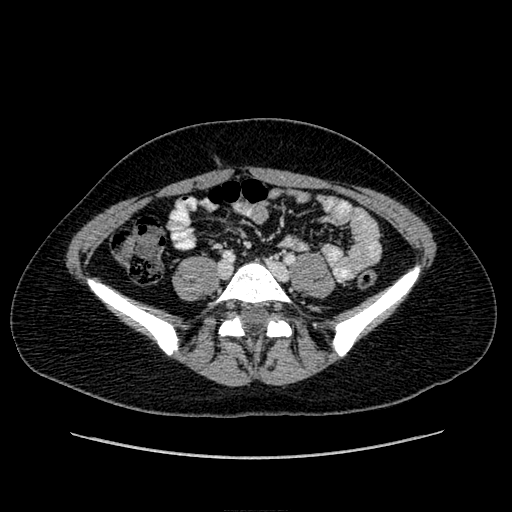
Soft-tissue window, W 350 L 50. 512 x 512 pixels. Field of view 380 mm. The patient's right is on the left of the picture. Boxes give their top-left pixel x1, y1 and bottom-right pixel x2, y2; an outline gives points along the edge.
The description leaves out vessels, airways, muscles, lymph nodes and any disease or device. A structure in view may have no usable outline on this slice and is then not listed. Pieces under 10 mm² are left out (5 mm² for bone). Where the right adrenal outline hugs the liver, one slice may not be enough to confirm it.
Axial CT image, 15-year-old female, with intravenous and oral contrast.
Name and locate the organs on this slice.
Large intestine: outline [145, 213, 152, 213, 162, 221, 166, 241, 160, 255, 164, 266, 161, 279, 151, 285, 141, 286, 112, 258, 109, 250, 109, 238, 117, 229, 129, 226]; outline [367, 268, 371, 268, 375, 272, 375, 280, 371, 286, 365, 289, 359, 289, 357, 287, 358, 279, 363, 271]. The small intestine is at outline [247, 178, 256, 178, 268, 187, 289, 187, 334, 195, 364, 208, 379, 228, 381, 257, 349, 281, 338, 282, 321, 248, 327, 242, 346, 255, 352, 245, 350, 229, 345, 225, 322, 223, 320, 220, 326, 211, 318, 200, 299, 203, 288, 198, 269, 200, 268, 215, 263, 224, 237, 213, 229, 203, 213, 210, 198, 205, 189, 215, 199, 240, 190, 249, 178, 250, 166, 226, 174, 201, 187, 194, 200, 199, 211, 187, 225, 180]. The bones are at outline [90, 280, 97, 284, 104, 285, 132, 305, 168, 323, 175, 332, 177, 338, 175, 344, 177, 349, 170, 354, 166, 353, 146, 327, 102, 299, 90, 286]; outline [251, 263, 263, 266, 272, 275, 289, 300, 283, 301, 272, 299, 256, 302, 244, 301, 237, 298, 218, 300, 237, 271]; outline [236, 317, 240, 321, 240, 325, 243, 330, 243, 335, 223, 336, 219, 332, 222, 324, 226, 320, 231, 321]; outline [271, 321, 276, 323, 284, 321, 290, 327, 291, 333, 288, 336, 269, 336, 267, 334, 267, 330, 269, 323]; outline [416, 268, 418, 269, 417, 277, 408, 290, 398, 300, 368, 323, 357, 335, 350, 348, 343, 355, 340, 355, 336, 351, 334, 345, 336, 326, 369, 307, 406, 274]. Skin surface: outline [247, 118, 307, 122, 354, 140, 391, 167, 457, 229, 485, 269, 495, 297, 497, 316, 493, 337, 483, 356, 472, 367, 408, 401, 373, 411, 327, 417, 251, 415, 237, 419, 208, 419, 201, 416, 160, 417, 114, 407, 48, 381, 26, 364, 12, 332, 12, 300, 27, 264, 56, 225, 118, 161, 149, 140, 193, 124].